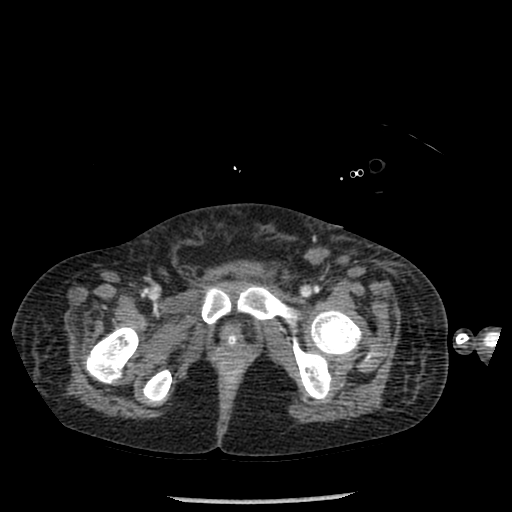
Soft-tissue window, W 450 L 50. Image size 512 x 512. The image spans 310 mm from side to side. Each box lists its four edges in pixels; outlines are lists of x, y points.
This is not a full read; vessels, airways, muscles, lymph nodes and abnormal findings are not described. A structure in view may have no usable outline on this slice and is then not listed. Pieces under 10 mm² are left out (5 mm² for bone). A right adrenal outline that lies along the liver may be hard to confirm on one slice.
Transverse CT slice, female, 8 years old, contrast-enhanced.
Outlined structures:
The right proximal femur is at outline (124, 327) (131, 328) (135, 331) (138, 338) (138, 344) (121, 367) (119, 378) (112, 383) (107, 383) (94, 376) (87, 368) (86, 363) (92, 348) (96, 344) (118, 329). Left proximal femur at outline (332, 310) (340, 312) (349, 318) (361, 332) (361, 339) (359, 343) (349, 351) (342, 353) (324, 352) (315, 344) (311, 337) (311, 325) (314, 318) (321, 312). Other bones at outline (164, 370) (167, 370) (171, 376) (171, 383) (169, 385) (167, 393) (160, 400) (151, 400) (144, 394) (144, 388) (146, 384) (155, 375); outline (213, 288) (222, 291) (229, 298) (230, 308) (227, 312) (218, 317) (212, 323) (208, 323) (202, 317) (202, 308) (207, 293); outline (251, 287) (263, 288) (268, 291) (288, 308) (292, 313) (291, 314) (295, 317) (286, 318) (279, 314) (276, 314) (268, 319) (259, 319) (249, 312) (240, 310) (238, 308) (238, 300) (240, 294); outline (294, 339) (298, 347) (304, 353) (317, 354) (321, 356) (326, 362) (330, 381) (329, 389) (322, 398) (316, 398) (310, 395) (302, 383) (299, 374) (299, 368) (293, 352). Outer skin contour at outline (233, 203) (280, 206) (335, 224) (399, 254) (427, 278) (443, 304) (454, 345) (442, 392) (418, 423) (388, 437) (297, 455) (244, 457) (219, 452) (178, 455) (135, 449) (85, 435) (68, 426) (53, 411) (32, 379) (14, 337) (16, 313) (35, 282) (50, 268) (72, 256) (121, 244) (190, 210).